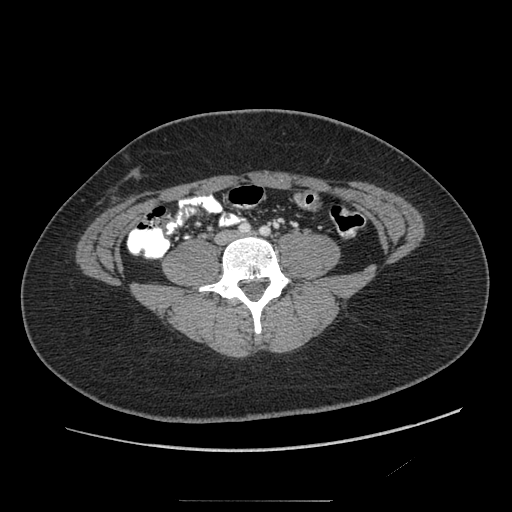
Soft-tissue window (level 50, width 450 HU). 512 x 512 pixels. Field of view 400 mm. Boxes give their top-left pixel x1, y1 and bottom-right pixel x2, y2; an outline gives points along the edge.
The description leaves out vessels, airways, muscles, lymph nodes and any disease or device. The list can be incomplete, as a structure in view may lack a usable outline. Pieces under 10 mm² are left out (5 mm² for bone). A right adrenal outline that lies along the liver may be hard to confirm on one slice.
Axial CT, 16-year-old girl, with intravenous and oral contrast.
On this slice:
- Large bowel: outline [162, 205, 167, 207, 162, 228, 164, 236, 169, 241, 169, 245, 165, 253, 159, 258, 147, 258, 132, 253, 128, 249, 128, 236, 131, 230, 146, 213, 153, 208]; outline [252, 183, 260, 184, 264, 188, 265, 192, 263, 200, 258, 205, 251, 208, 241, 208, 229, 205, 227, 203, 226, 193, 230, 188, 234, 186]; outline [302, 190, 308, 190, 318, 193, 321, 197, 321, 206, 314, 211, 300, 207, 294, 200, 294, 196]; outline [335, 202, 340, 202, 349, 211, 359, 212, 365, 217, 365, 224, 349, 239, 342, 239, 340, 237, 334, 221, 329, 213, 329, 207]
- Small bowel: outline [200, 194, 212, 194, 227, 211, 244, 217, 246, 221, 242, 221, 227, 227, 219, 227, 218, 216, 216, 214, 202, 212, 190, 217, 178, 229, 167, 236, 165, 231, 166, 222, 177, 210, 180, 199]
- Bone: outline [247, 237, 264, 240, 271, 246, 280, 271, 288, 280, 280, 294, 270, 299, 262, 308, 259, 333, 254, 330, 250, 309, 241, 300, 236, 297, 227, 298, 210, 290, 200, 290, 202, 286, 215, 284, 221, 279, 226, 248, 232, 242] with a hole [253, 273, 258, 278, 267, 277, 270, 281, 263, 295, 256, 302, 252, 302, 245, 295, 238, 283, 241, 279, 252, 279]
- Body surface (skin): outline [253, 108, 307, 112, 364, 130, 414, 160, 454, 198, 479, 237, 489, 275, 487, 305, 475, 339, 450, 365, 419, 383, 372, 401, 320, 413, 220, 423, 170, 423, 116, 411, 91, 400, 53, 373, 28, 339, 20, 291, 34, 246, 60, 207, 106, 161, 140, 135, 196, 114]